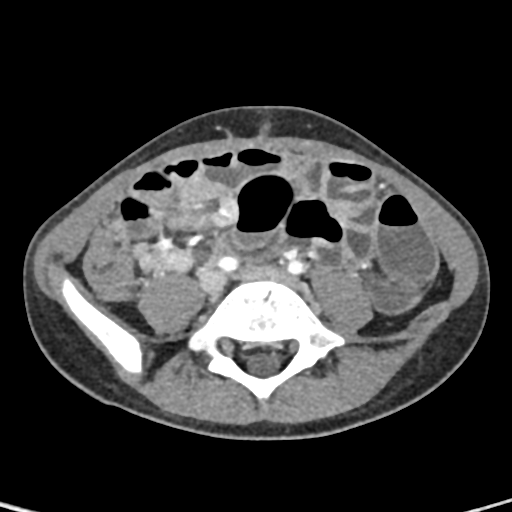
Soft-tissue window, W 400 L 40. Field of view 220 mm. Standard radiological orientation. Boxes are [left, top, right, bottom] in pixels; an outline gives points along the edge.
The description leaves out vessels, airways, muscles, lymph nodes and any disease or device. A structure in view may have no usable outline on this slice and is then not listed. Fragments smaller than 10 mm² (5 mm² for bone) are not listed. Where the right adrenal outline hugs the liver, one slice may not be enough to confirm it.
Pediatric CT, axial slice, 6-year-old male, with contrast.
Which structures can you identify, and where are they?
Large intestine at outline 114,220 120,222 128,240 133,294 128,299 108,301 101,299 92,289 83,269 83,259 95,232; outline 266,172 286,177 294,187 295,198 278,228 265,243 254,249 239,249 231,240 232,228 237,215 236,194 249,178; outline 396,192 405,196 429,232 437,251 437,270 434,277 423,286 421,297 413,307 400,313 386,314 371,303 364,280 370,274 382,278 385,276 376,252 375,224 382,201. The small intestine is at outline 245,147 290,151 369,166 375,174 373,190 378,200 371,255 358,268 320,269 308,250 291,247 269,260 249,263 228,255 219,247 216,241 221,232 219,229 165,229 148,239 150,245 159,250 187,249 193,255 193,265 187,272 145,272 132,255 130,239 117,209 120,197 149,168 179,158 with a hole 269,170 284,173 292,179 297,189 296,199 268,243 252,251 237,250 229,240 235,214 235,190 249,175. The bones are at outline 66,279 89,304 136,340 141,355 140,370 138,372 127,370 116,360 102,341 73,312 62,291; outline 257,281 273,281 289,288 326,329 343,339 342,344 332,347 312,365 293,374 267,397 261,398 233,378 211,371 208,367 213,356 205,347 194,349 190,346 194,334 208,322 233,290 with a hole 220,335 243,341 295,338 300,346 282,372 261,379 243,372 232,360 215,350 213,341. Skin surface at outline 252,105 305,108 348,126 441,194 477,234 487,259 490,282 489,304 481,333 460,366 438,387 407,407 375,421 320,437 267,441 211,437 157,423 94,399 63,377 40,349 28,321 23,293 26,252 40,226 112,166 169,128 214,110.